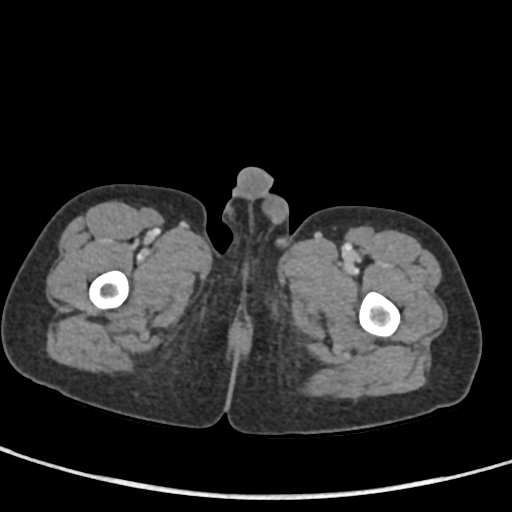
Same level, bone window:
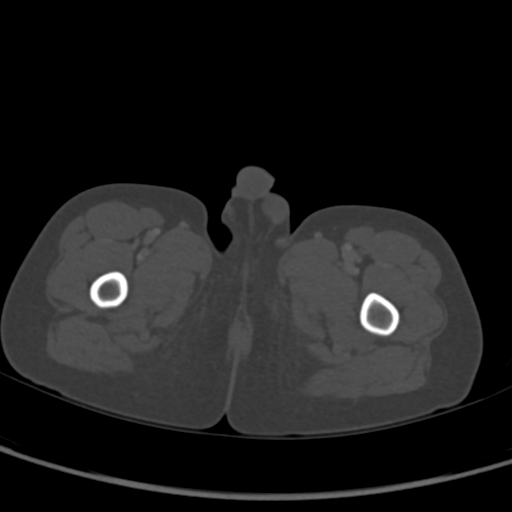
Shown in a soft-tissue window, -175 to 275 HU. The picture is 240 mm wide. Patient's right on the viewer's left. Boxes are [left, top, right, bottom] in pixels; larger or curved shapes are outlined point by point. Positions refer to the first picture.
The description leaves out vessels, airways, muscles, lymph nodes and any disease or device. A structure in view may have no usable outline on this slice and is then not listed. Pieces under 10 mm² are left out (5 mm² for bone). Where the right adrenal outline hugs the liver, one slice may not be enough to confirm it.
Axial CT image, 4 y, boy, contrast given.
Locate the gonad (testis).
At [262, 196, 287, 221]; 1.1 cm².
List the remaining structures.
Bones: [89, 271, 128, 308]; [359, 292, 399, 336]
Skin surface: outline 251,169 268,176 296,217 302,218 336,206 387,208 420,219 443,238 463,274 481,329 479,363 463,398 424,418 383,429 327,437 258,438 222,424 185,431 101,413 28,379 1,354 1,301 46,224 72,198 87,190 112,184 171,188 196,199 209,214 213,231 220,237 223,234 222,210 237,179